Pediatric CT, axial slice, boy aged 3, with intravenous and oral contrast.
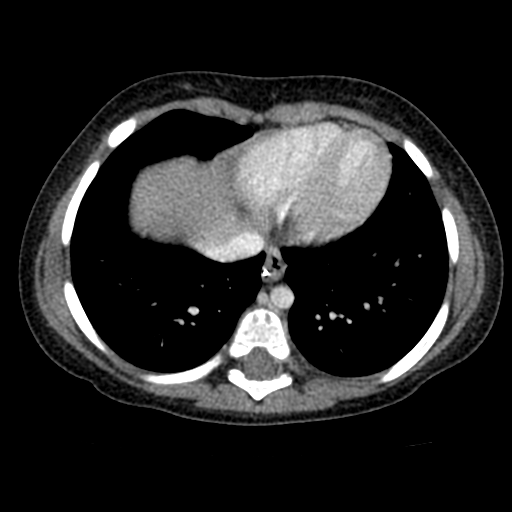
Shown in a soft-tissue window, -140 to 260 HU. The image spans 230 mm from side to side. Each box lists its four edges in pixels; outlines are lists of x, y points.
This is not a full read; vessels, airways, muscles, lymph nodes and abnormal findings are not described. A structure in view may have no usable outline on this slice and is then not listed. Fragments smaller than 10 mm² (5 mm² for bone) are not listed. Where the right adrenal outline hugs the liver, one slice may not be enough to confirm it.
Anatomy:
| Organ or tissue | Where |
|---|---|
| Right lung | outline (173, 111) (225, 120) (245, 128) (247, 133) (208, 156) (184, 151) (140, 165) (125, 196) (123, 221) (126, 231) (139, 242) (183, 249) (213, 262) (232, 264) (261, 258) (261, 265) (255, 296) (237, 317) (226, 340) (196, 365) (161, 371) (140, 366) (123, 357) (90, 320) (74, 282) (72, 237) (84, 196) (109, 157) (132, 135) with a hole (192, 304) (200, 312) (193, 319) (193, 324) (180, 326) (175, 319); 51.3 cm² |
| Liver | outline (235, 147) (237, 150) (230, 169) (242, 220) (230, 238) (212, 245) (197, 245) (150, 239) (134, 231) (129, 219) (130, 200) (134, 180) (142, 170) (175, 158) (209, 163); 17.2 cm² |
| Heart | outline (323, 121) (349, 122) (372, 131) (386, 145) (390, 170) (381, 198) (361, 223) (324, 242) (307, 243) (286, 237) (271, 223) (251, 212) (236, 187) (232, 165) (243, 147) (265, 135) (291, 126); 29.5 cm² |
| Spinal canal | left=245, top=350, right=275, bottom=378 |
| Esophagus | left=262, top=250, right=283, bottom=282; 1.1 cm² |
| Left lung | outline (401, 164) (411, 166) (423, 177) (437, 208) (446, 260) (441, 298) (420, 337) (394, 361) (367, 373) (334, 373) (311, 361) (292, 336) (290, 313) (296, 302) (296, 293) (286, 275) (292, 262) (304, 253) (325, 254) (325, 264) (329, 267) (332, 258) (372, 219) (393, 179) (402, 174) (399, 171) with a hole (375, 293) (386, 297) (386, 314) (368, 313) (361, 307) (361, 302) with a hole (326, 302) (336, 309) (346, 308) (354, 322) (350, 326) (339, 321) (327, 322) (318, 332) (312, 316) (317, 311) (324, 311); 40.1 cm² |
| Bones | outline (94, 162) (98, 163) (97, 170) (81, 197) (75, 213) (69, 239) (67, 243) (64, 243) (62, 241) (62, 226) (66, 210) (80, 180) (86, 170); outline (66, 283) (69, 283) (72, 286) (79, 303) (103, 349) (97, 346) (83, 332) (72, 315) (68, 307) (64, 293) (64, 287); left=108, top=119, right=135, bottom=146; outline (215, 358) (218, 358) (218, 362) (216, 365) (213, 366) (202, 376) (191, 381) (179, 383) (157, 383) (148, 379) (149, 376) (163, 376) (186, 372) (202, 366); outline (234, 369) (240, 371) (248, 380) (272, 380) (284, 374) (291, 379) (291, 382) (286, 386) (271, 391) (260, 399) (255, 399) (246, 390) (236, 385) (229, 379) (228, 376) (230, 371); left=230, top=309, right=288, bottom=359; outline (445, 304) (447, 306) (447, 315) (445, 321) (439, 334) (426, 352) (403, 373) (392, 379) (385, 381) (383, 380) (383, 377) (421, 340) (433, 323) (441, 308); left=404, top=141, right=431, bottom=176; outline (444, 209) (446, 209) (451, 214) (456, 226) (458, 236) (458, 255) (455, 261) (452, 259) (448, 248) (448, 242) (442, 213) |
| Skin surface | outline (177, 71) (216, 71) (251, 76) (347, 76) (383, 86) (421, 110) (473, 172) (497, 225) (503, 258) (502, 291) (495, 319) (480, 345) (465, 359) (391, 405) (348, 417) (281, 425) (210, 423) (129, 405) (108, 397) (57, 365) (32, 334) (20, 300) (20, 247) (34, 201) (61, 155) (111, 98) (138, 81) |